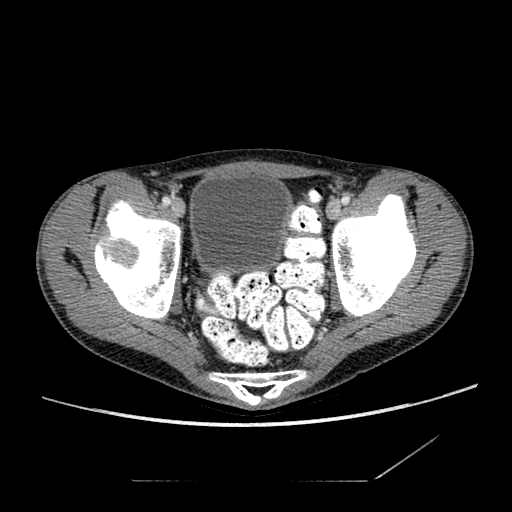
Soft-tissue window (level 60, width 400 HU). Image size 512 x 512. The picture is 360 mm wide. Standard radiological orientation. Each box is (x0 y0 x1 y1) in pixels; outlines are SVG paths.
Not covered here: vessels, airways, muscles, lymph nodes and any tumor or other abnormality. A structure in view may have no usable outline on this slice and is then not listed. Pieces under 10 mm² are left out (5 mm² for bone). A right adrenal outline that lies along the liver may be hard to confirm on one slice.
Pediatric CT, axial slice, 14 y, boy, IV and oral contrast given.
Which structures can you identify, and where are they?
| Label | Position |
|---|---|
| Large intestine | outline M315 185L325 190V196L319 203L324 217L322 233L326 246L325 305L321 322L308 344L300 350L273 351L261 332L243 320L198 312L195 294L203 278L228 275L236 283L244 274L268 271L278 264L283 255L292 208Z; about 52.3 cm² on this slice |
| Urinary bladder | outline M232 175L271 177L284 184L289 192L290 209L280 256L268 269L212 273L203 270L199 264L190 227L192 192L207 178Z; about 42.9 cm² on this slice |
| Rectum | outline M209 316L235 322L238 331L245 338L262 342L268 349L267 362L260 366H247L222 359L201 330L202 321Z; about 10.1 cm² on this slice |
| Skeleton | outline M120 200L138 215L166 220L180 230L173 294L168 310L160 318H147L128 311L96 269L94 252L101 241L103 256L105 258L109 254L113 262L129 268L138 258L135 245L123 238L108 239L110 231L106 218Z; outline M293 370L305 372V376L285 386L276 397L267 398L264 396L275 385L274 384L264 386L243 384L242 386L249 393L260 398L259 402L255 405H252L238 398L228 386L210 378V375H213L214 373H275L290 372Z with a hole M293 372H296L298 375L285 381L270 379L275 375Z with a hole M220 375L223 377L227 375L230 377H244L245 379L232 382L219 378L218 377Z with a hole M261 377L267 380L263 383H252L246 380Z; outline M389 194L401 199L416 255L409 271L379 308L354 315L344 307L340 298L332 235L338 223L345 218L375 215Z |
| Outer skin contour | outline M236 148L297 150L352 162L394 166L427 176L443 186L463 210L473 240L469 282L448 321L423 343L391 361L335 389L262 414L243 413L182 393L103 359L77 342L51 311L36 274L39 229L55 200L75 183L99 172Z |